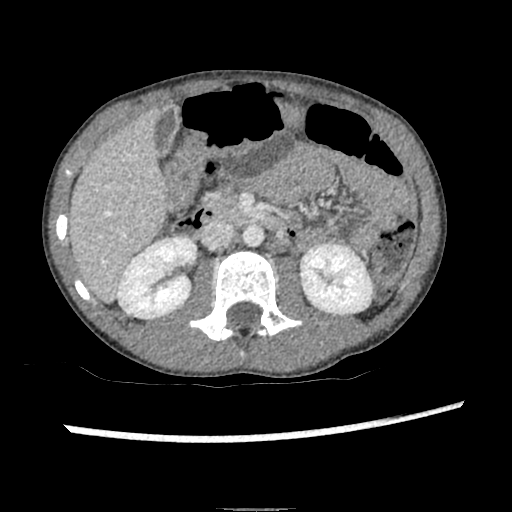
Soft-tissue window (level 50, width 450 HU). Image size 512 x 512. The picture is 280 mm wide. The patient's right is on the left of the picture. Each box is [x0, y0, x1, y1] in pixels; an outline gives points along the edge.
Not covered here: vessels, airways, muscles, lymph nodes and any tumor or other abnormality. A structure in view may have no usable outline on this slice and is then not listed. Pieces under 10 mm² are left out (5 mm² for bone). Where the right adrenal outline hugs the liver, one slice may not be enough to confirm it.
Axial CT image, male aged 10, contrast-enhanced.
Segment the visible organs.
[{"structure": "spinal canal", "location": ["[226, 302, 260, 325]"]},
{"structure": "liver", "location": ["outline 152,109 158,111 153,120 151,141 164,188 164,214 156,234 121,270 115,285 115,299 105,303 88,286 74,258 70,242 71,198 91,156 118,131"]},
{"structure": "gallbladder", "location": ["[153, 104, 178, 157]"]},
{"structure": "pancreas", "location": ["[209, 194, 250, 229]"]},
{"structure": "duodenum", "location": ["[169, 208, 212, 236]"]},
{"structure": "small intestine", "location": ["outline 313,101 349,108 367,118 394,150 415,189 417,217 399,214 392,225 362,251 336,241 314,243 299,255 286,247 283,229 288,223 319,224 340,215 351,215 363,222 370,219 371,214 363,201 365,192 353,192 346,174 339,169 335,171 330,187 283,205 263,199 249,190 234,193 200,189 200,179 208,160 237,154 301,130 307,107"]},
{"structure": "large intestine", "location": ["outline 251,81 262,82 300,103 305,109 302,126 232,153 208,157 197,181 194,200 164,225 167,195 163,174 185,133 181,126 182,101 195,94", "outline 400,216 410,217 418,225 415,244 396,289 385,302 378,303 375,300 375,287 370,270 369,248 383,232 394,225"]},
{"structure": "right kidney", "location": ["outline 175,237 190,239 196,249 195,257 192,261 182,263 165,273 150,288 155,292 156,287 162,282 184,274 190,281 187,299 176,310 158,317 139,318 129,315 120,307 117,295 118,284 125,268 148,246 162,239"]},
{"structure": "left kidney", "location": ["outline 318,244 347,246 359,256 372,282 372,298 366,308 356,313 336,314 318,309 308,300 302,287 300,260 310,248"]},
{"structure": "skeleton", "location": ["[56, 215, 67, 239]", "[75, 280, 89, 299]", "outline 242,251 255,253 270,264 273,275 277,278 275,303 278,309 286,317 299,320 301,323 272,335 261,335 258,332 265,327 261,323 263,308 250,299 243,299 233,303 226,310 224,327 232,333 225,339 214,340 198,327 192,327 190,322 211,313 220,265 228,256"]},
{"structure": "outer skin contour", "location": ["outline 213,70 291,72 322,78 361,92 391,108 409,123 437,172 445,204 446,231 441,261 427,293 409,318 384,341 319,373 293,378 254,375 200,378 160,373 127,358 95,335 69,305 48,265 42,238 46,189 60,153 79,127 98,108 124,93 176,76"]}]